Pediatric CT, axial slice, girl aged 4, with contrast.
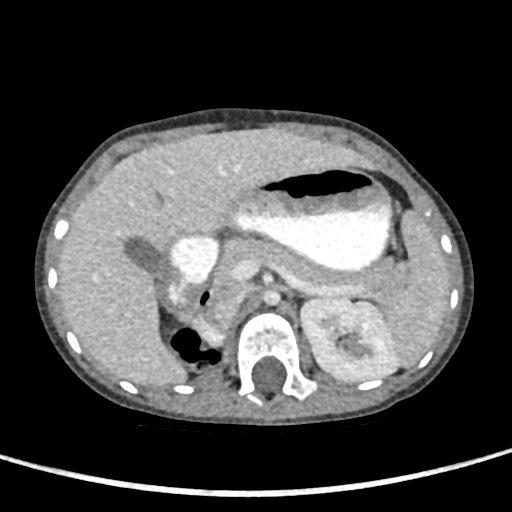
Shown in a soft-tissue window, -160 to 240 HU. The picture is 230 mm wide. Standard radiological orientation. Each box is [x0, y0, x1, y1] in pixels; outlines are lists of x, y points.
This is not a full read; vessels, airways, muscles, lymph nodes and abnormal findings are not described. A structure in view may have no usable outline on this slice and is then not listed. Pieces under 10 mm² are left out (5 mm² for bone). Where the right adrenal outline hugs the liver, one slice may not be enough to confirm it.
Outlined structures:
Spinal canal at [252, 357, 285, 392]. Liver at outline 245,129 284,130 307,136 356,152 372,166 324,166 265,179 242,193 214,228 178,231 161,248 139,233 126,235 121,241 121,251 132,265 151,278 159,340 183,367 186,377 177,383 146,385 109,372 77,337 66,315 60,292 60,259 76,209 108,170 137,150 182,138. The gallbladder is at [123, 235, 163, 272]. The spleen is at outline 408,210 417,212 425,220 441,247 447,265 449,294 443,322 432,344 415,362 402,365 386,305 404,288 409,277 410,257 402,234 402,220. The stomach is at outline 337,167 367,172 392,199 394,230 391,244 385,256 374,265 355,272 333,271 268,237 238,234 223,242 213,275 203,286 192,287 168,274 164,251 174,235 213,232 248,191 266,181. Pancreas: outline 236,237 253,237 270,241 333,273 357,274 375,267 396,270 404,274 405,283 397,292 376,300 370,297 369,289 363,284 313,283 305,281 273,261 247,256 239,259 231,270 231,277 243,285 242,290 237,293 225,293 216,286 215,275 225,245. The duodenum is at outline 164,276 198,291 211,285 217,290 217,295 213,301 213,311 217,320 227,331 227,335 220,345 211,344 194,325 180,318 162,304 157,294 157,284. Small intestine: [381, 255, 395, 268]. Large intestine: [168, 324, 223, 373]. The left kidney is at outline 321,296 367,300 379,308 387,322 398,358 397,368 391,374 346,381 326,373 320,367 302,326 300,309 306,300. The bones are at [48, 271, 56, 285]; [55, 221, 67, 237]; [68, 334, 79, 349]; [122, 382, 134, 392]; [177, 386, 191, 393]; outline 262,314 277,315 284,319 291,328 297,347 299,370 307,380 314,384 314,388 302,398 284,391 287,371 283,363 273,355 264,355 253,365 251,369 253,388 248,395 241,392 242,381 238,361 240,336 247,323; [361, 380, 379, 389]; [420, 352, 431, 365]; [442, 237, 450, 250]; [451, 292, 457, 305]. The skin surface is at outline 213,108 297,110 336,116 360,124 400,152 448,205 469,249 473,300 467,326 455,351 438,374 419,391 377,413 341,421 269,427 191,423 121,406 89,387 63,360 42,322 34,283 38,237 52,204 88,156 115,133 136,124.